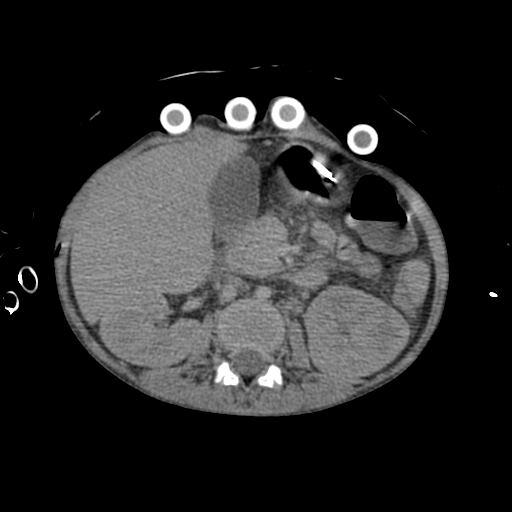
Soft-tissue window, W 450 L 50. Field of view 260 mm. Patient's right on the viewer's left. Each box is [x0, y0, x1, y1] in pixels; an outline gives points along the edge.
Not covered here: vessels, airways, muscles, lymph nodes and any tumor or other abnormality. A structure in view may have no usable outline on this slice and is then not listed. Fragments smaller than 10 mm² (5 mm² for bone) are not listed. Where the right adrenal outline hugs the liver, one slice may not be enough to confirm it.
Axial CT image, boy aged 6, with intravenous contrast.
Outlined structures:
The liver is at outline 211,137 232,139 245,147 238,156 218,166 207,187 206,199 213,218 209,237 212,264 208,273 196,287 186,292 134,289 109,304 90,323 76,295 72,252 76,227 92,192 116,170 145,152 167,144. The gallbladder is at outline 241,157 253,159 258,166 257,204 246,227 231,241 226,242 215,233 215,220 208,201 208,191 219,169 226,162. The spleen is at [404, 260, 430, 306]. Stomach: outline 293,141 302,141 313,146 340,167 348,188 348,197 344,203 334,207 317,207 283,187 274,168 273,159 281,146. The pancreas is at [244, 217, 287, 277]. The duodenum is at outline 257,220 260,220 259,227 249,240 243,252 242,258 248,265 247,269 243,273 230,271 227,268 224,260 224,254 227,248; [287, 266, 327, 286]. The small intestine is at outline 318,217 324,218 340,234 346,234 351,237 363,254 368,252 374,253 381,263 380,275 378,277 369,277 338,269 328,269 306,260 304,257 316,244 310,227 313,220. The large intestine is at outline 363,172 373,172 382,176 400,197 417,233 418,245 414,249 398,255 375,251 364,244 354,229 344,223 342,218 344,207 350,200 356,179; outline 400,270 405,294 409,302 416,309 415,319 412,319 405,315 392,302 393,291. The right kidney is at outline 137,291 153,291 166,298 172,311 168,319 170,325 179,318 193,318 200,323 197,340 185,358 166,366 142,366 118,357 102,341 98,325 103,314 121,299. Left kidney at outline 331,286 357,290 386,303 409,327 409,337 401,350 372,373 353,377 330,375 320,371 310,357 304,316 312,301. Skeleton: [216, 362, 238, 384]; [258, 365, 281, 387]. Outer skin contour at outline 306,110 358,159 370,166 381,166 410,185 435,216 447,252 448,282 439,323 426,347 403,372 382,386 345,403 297,415 230,415 189,409 151,397 116,377 78,340 64,315 57,292 54,272 56,238 60,220 73,195 96,169 150,130 168,137 179,137 211,116 238,132 249,134 269,115 282,126 294,127.